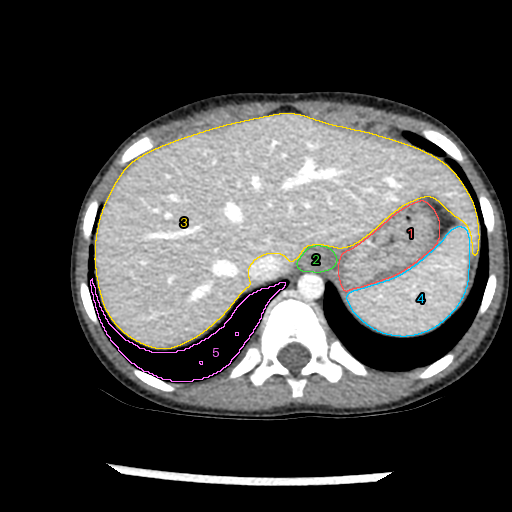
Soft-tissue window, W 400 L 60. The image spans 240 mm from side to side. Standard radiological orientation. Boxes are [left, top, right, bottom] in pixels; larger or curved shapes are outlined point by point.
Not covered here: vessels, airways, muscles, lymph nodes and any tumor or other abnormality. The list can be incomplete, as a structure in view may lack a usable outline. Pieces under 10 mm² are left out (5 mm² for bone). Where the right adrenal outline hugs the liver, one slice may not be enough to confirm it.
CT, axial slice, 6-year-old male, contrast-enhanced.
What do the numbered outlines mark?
1: stomach
2: esophagus
3: liver
4: spleen
5: right lung
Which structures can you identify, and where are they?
Spinal canal: [277, 342, 311, 371]
Right lung: outline 92,278 99,305 108,322 126,340 152,352 175,352 198,343 222,327 249,294 279,282 285,282 285,285 269,300 253,332 228,365 202,379 171,381 143,371 131,363 110,340 95,307 90,285; 12.4 cm²
Left lung: outline 483,243 487,256 487,278 477,310 463,334 430,363 409,369 381,369 368,365 344,344 326,318 324,293 329,284 335,289 345,311 362,328 376,336 391,340 411,340 432,334 466,303 478,275; [406, 133, 442, 154]; [452, 163, 463, 178]; 12.4 cm²
Esophagus: [296, 245, 337, 272]; 1.9 cm²
Liver: outline 279,113 300,114 376,134 418,148 442,161 456,174 473,202 479,234 477,253 472,253 467,226 437,200 425,196 400,207 353,245 342,248 308,245 293,261 279,253 258,257 248,269 249,286 211,326 180,345 155,348 128,336 104,307 94,259 100,215 123,170 143,154 175,140 226,124; 108.9 cm²
Spleen: outline 457,226 464,227 469,237 468,281 460,302 442,322 418,334 391,335 373,329 352,311 346,299 349,292 401,274; 16.4 cm²
Stomach: outline 420,200 434,209 439,220 439,238 434,247 412,265 391,277 343,290 338,276 341,254 366,238 396,212; 11.4 cm²
Bones: [80, 285, 95, 319]; [84, 203, 97, 234]; [122, 138, 151, 161]; [136, 371, 171, 391]; outline 287,300 297,300 309,310 323,329 327,344 338,343 365,372 361,375 343,367 340,377 335,381 317,372 304,374 302,371 310,360 311,353 302,343 291,341 276,354 286,370 285,373 274,373 258,385 251,379 254,371 252,369 236,377 232,376 232,371 247,352 261,347 262,334 273,308; [290, 380, 304, 396]; [422, 355, 451, 377]; [425, 130, 461, 159]; [480, 198, 493, 229]; [482, 276, 495, 309]
Skin surface: outline 316,91 367,94 415,108 448,128 473,157 488,180 510,231 510,300 490,344 479,360 451,384 404,407 378,415 289,415 274,419 201,417 173,411 140,396 119,381 99,358 82,327 74,302 74,235 92,182 113,152 131,134 181,106 232,93